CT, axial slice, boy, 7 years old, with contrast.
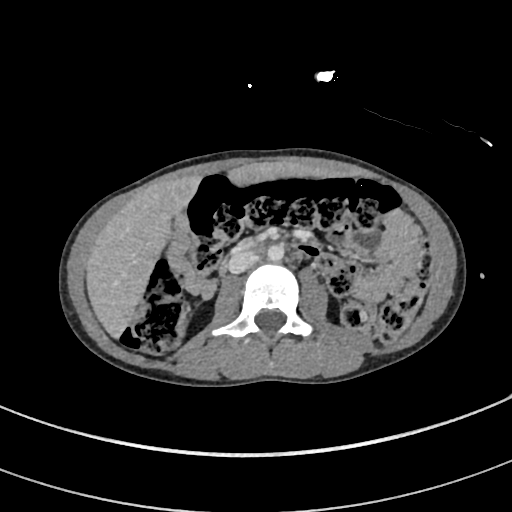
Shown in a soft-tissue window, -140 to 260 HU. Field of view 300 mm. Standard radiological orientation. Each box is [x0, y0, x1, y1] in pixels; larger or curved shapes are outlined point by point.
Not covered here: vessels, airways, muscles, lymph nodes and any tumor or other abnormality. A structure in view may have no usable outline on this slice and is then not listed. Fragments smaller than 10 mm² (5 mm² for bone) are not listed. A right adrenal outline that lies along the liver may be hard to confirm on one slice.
Outlined structures:
[{"structure": "liver", "location": ["outline 192,176 201,177 186,203 170,218 167,237 145,287 119,335 113,337 100,322 90,300 87,270 93,245 110,218 134,195 163,181", "outline 270,161 298,162 354,172 355,174 346,176 281,176 245,184 234,183 228,174 229,171 234,168"], "area": "about 35.5 cm² on this slice"},
{"structure": "large intestine", "location": ["outline 161,256 167,258 182,287 181,292 185,298 184,332 174,348 157,355 127,348 119,342 118,338 132,317", "outline 211,173 225,174 236,186 278,178 372,178 394,187 402,197 403,205 379,216 369,230 363,229 349,215 328,229 305,229 292,225 270,225 263,229 246,227 236,240 223,245 223,257 212,272 200,276 190,258 192,239 185,209 203,177", "outline 292,243 309,244 322,251 335,254 344,261 354,260 359,262 362,265 362,271 356,288 350,293 342,296 334,295 329,289 324,276 318,269 315,260 305,252 293,247 291,245", "outline 422,238 428,238 430,241 433,277 423,294 419,309 406,329 394,342 384,343 379,339 371,339 363,331 345,325 340,316 343,306 348,302 368,302 379,308 387,300 400,294 406,283 415,275 421,253 420,241"], "area": "about 71.3 cm² on this slice"},
{"structure": "small intestine", "location": ["outline 178,214 183,214 185,218 187,235 189,238 189,243 183,255 184,257 190,263 193,272 197,277 208,280 216,278 217,280 217,287 209,299 205,300 199,294 194,295 184,287 184,276 175,271 166,255 166,250 172,239 175,217", "outline 396,211 410,216 422,231 418,242 420,252 412,277 405,278 397,295 388,293 380,302 354,297 352,294 359,286 364,270 377,272 381,267 380,263 372,255 361,255 349,247 328,241 325,236 329,230 349,217 365,232 374,228 384,231 386,228 380,218"], "area": "about 22.2 cm² on this slice"},
{"structure": "skeleton", "location": ["outline 264,266 284,267 293,275 298,289 295,313 311,327 310,332 307,335 281,332 280,329 287,321 287,315 278,307 262,307 253,317 258,328 257,331 248,332 238,337 226,333 214,335 212,333 214,330 230,324 239,316 242,311 246,282 254,271"]},
{"structure": "outer skin contour", "location": ["outline 282,148 314,148 357,158 417,187 446,213 463,246 466,278 455,314 434,339 395,363 343,381 321,384 260,381 225,387 198,387 148,379 120,369 96,355 77,337 62,309 58,275 65,243 77,222 93,205 108,194 187,158 229,150"]}]